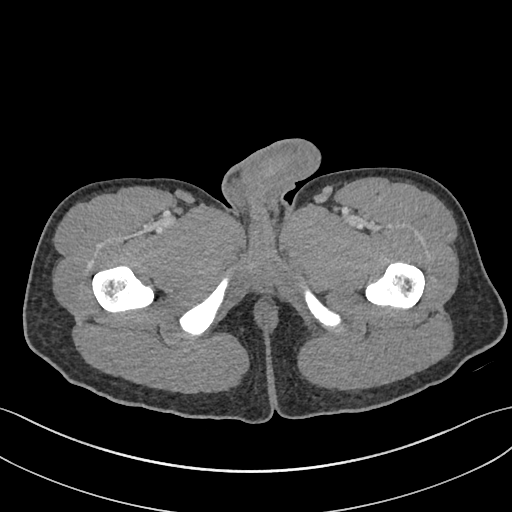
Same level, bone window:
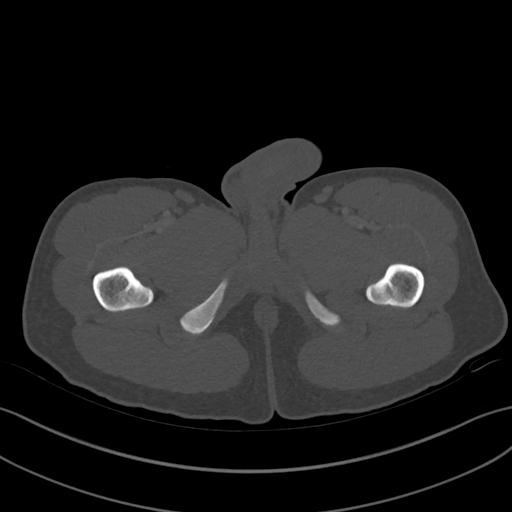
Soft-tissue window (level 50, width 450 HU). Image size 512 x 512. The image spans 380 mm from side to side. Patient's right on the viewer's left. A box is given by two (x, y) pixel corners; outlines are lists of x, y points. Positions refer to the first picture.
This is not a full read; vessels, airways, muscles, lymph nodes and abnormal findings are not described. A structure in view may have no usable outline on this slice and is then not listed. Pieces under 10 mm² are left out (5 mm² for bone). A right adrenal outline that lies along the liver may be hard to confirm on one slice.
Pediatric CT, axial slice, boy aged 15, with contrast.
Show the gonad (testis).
Outline (229, 182) (235, 182) (238, 184) (245, 200) (245, 206) (243, 208) (240, 208) (235, 205) (226, 195) (224, 186); 2.1 cm².
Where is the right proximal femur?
Outline (119, 266) (130, 269) (143, 285) (152, 290) (153, 299) (149, 304) (138, 308) (108, 311) (99, 303) (92, 287) (94, 276) (98, 272); 11.3 cm².
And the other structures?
- Left proximal femur: outline (392, 263) (409, 264) (416, 267) (423, 274) (423, 291) (419, 299) (411, 307) (375, 304) (366, 297) (366, 288) (380, 279) (388, 266); 10.9 cm²
- Other bones: outline (224, 279) (226, 279) (227, 283) (223, 292) (223, 297) (211, 323) (199, 334) (192, 334) (187, 332) (180, 324) (180, 319) (182, 316) (206, 299); outline (306, 291) (308, 291) (325, 308) (336, 314) (339, 317) (339, 322) (334, 326) (329, 326) (321, 322) (312, 313) (308, 306) (305, 297)
- Skin surface: outline (287, 139) (311, 143) (319, 153) (323, 172) (399, 168) (428, 176) (447, 189) (465, 214) (483, 267) (507, 313) (507, 327) (499, 340) (443, 381) (393, 403) (357, 413) (304, 419) (277, 415) (257, 423) (235, 419) (194, 419) (116, 403) (72, 383) (33, 351) (26, 340) (22, 321) (26, 286) (42, 231) (64, 199) (89, 184) (119, 178) (179, 180) (217, 195) (233, 166) (254, 152)